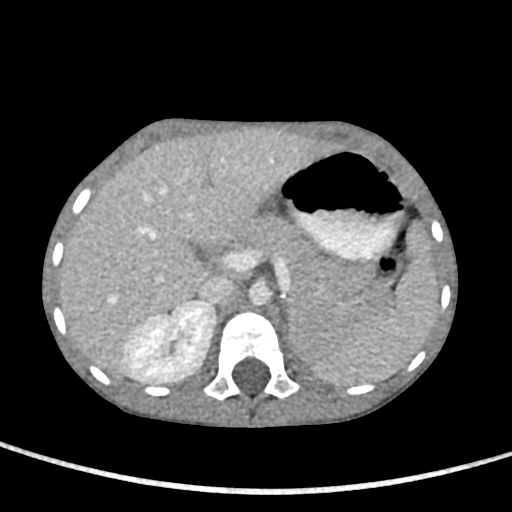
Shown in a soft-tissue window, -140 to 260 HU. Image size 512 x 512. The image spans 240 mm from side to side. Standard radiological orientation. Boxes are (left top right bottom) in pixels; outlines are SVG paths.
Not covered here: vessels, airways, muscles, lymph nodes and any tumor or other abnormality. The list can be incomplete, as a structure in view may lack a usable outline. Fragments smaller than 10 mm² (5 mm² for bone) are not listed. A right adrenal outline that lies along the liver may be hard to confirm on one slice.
Axial CT image, 5-year-old male, with contrast.
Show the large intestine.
Outline M404 226L406 227L405 251L401 254V271L399 275L394 278L381 277L378 274L376 262L390 249L398 233Z; about 1.9 cm² on this slice.
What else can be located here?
- Liver: outline M239 127L299 132L338 140L345 146L310 161L276 182L245 226L212 253L193 240L191 252L202 262L211 264L212 272L193 297L180 301L170 312L152 313L142 318L126 331L119 351L122 375L119 379L111 377L75 347L61 305L64 251L79 216L93 196L148 147L173 138Z; about 70.6 cm² on this slice
- Right kidney: outline M187 300H202L211 304L216 315L213 335L198 371L188 379L172 384L147 383L125 375L120 366V353L131 327L151 315L170 314L175 306Z; about 13.2 cm² on this slice
- Gallbladder: (192 242 211 261)
- Pancreas: outline M263 210H272L288 218L318 250L338 261L374 264L376 276L372 285L356 296L340 295L321 286L282 254L261 246H241L220 256L214 255L236 237L257 212Z; about 10.6 cm² on this slice
- Spinal canal: outline M248 357H253L260 360L265 364L270 373L269 380L265 386L260 391L254 394L243 391L232 378V370L234 366L239 361Z
- Stomach: outline M348 148L368 154L384 165L395 176L408 200L407 212L393 242L373 262H349L329 255L312 243L287 216L268 204L272 189L284 178L324 156Z; about 23.9 cm² on this slice
- Small intestine: outline M288 264L322 288L343 298L359 297L378 278L383 279L394 290L393 308L387 314L361 322L324 357L308 366L293 355L286 339L285 318L291 286Z; about 12.7 cm² on this slice
- Spleen: outline M415 218L421 219L427 230L438 266L439 307L430 336L409 362L387 379L351 386L324 383L314 374V365L361 324L387 316L394 310L395 293L407 253V229Z; about 19.5 cm² on this slice
- Skeleton: (52 243 63 264); (54 308 65 333); (73 189 90 213); (90 366 109 384); (145 386 168 395); outline M242 313L262 316L270 323L277 338L278 349L282 354L283 369L287 377L298 385L295 391L282 398L266 393L265 388L272 375L268 365L254 355L245 356L232 368L231 378L239 390L238 393L220 400L204 391L218 374V359L224 328L230 320Z; (347 385 373 394); (408 352 424 370); (432 221 442 241); (441 286 450 308)
- Outer skin contour: outline M167 118L341 121L377 134L412 165L434 197L449 229L457 263V300L441 349L409 387L378 409L340 423L274 428L193 427L131 415L100 396L73 370L52 335L42 301V268L50 233L73 189L99 162L141 128Z